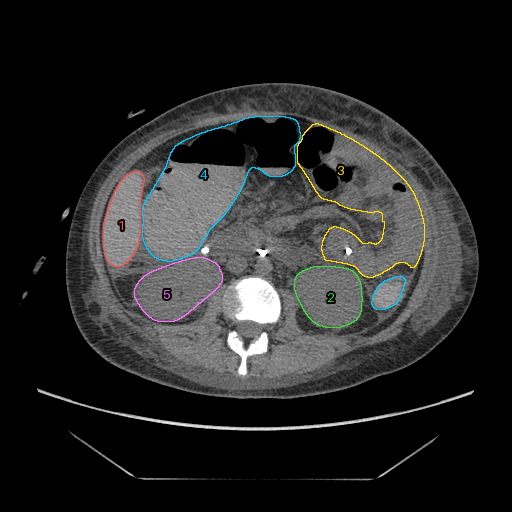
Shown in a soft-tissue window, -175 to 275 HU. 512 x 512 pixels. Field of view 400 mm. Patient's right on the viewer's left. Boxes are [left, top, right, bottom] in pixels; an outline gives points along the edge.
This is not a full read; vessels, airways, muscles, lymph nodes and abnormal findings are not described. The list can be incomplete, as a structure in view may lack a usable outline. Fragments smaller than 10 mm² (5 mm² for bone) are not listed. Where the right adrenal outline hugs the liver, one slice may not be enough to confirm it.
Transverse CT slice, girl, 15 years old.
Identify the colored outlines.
1: liver
2: left kidney
3: small intestine
4: large intestine
5: right kidney
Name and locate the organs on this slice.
[{"structure": "liver", "location": ["outline 134,171 139,171 144,177 140,197 139,240 131,258 123,265 114,266 107,261 104,254 103,223 116,187 127,174"]},
{"structure": "right kidney", "location": ["outline 195,257 207,258 219,266 222,274 219,286 177,320 157,321 149,317 134,297 134,288 138,281 153,270"]},
{"structure": "large intestine", "location": ["outline 254,116 285,116 297,121 300,138 294,146 293,169 282,176 269,176 252,167 228,210 194,253 172,261 154,257 142,238 142,207 174,146 201,132", "[371, 275, 405, 309]"]},
{"structure": "duodenum", "location": ["outline 237,222 247,222 277,238 313,247 318,261 289,267 275,257 264,257 249,253 220,256 205,256 202,254 202,246 214,230"]},
{"structure": "left kidney", "location": ["outline 313,266 348,268 357,275 361,284 362,301 361,311 356,320 340,327 325,327 316,324 307,316 296,296 294,279 299,272"]},
{"structure": "small intestine", "location": ["outline 315,123 363,145 389,164 409,185 424,223 423,246 414,267 399,262 378,275 367,277 352,265 324,259 321,245 329,228 343,228 363,243 375,244 382,237 384,222 378,211 350,209 321,198 315,191 297,163 297,145 304,132"]},
{"structure": "bones", "location": ["outline 232,332 236,334 236,337 241,342 242,347 245,350 263,333 267,337 266,349 261,353 252,354 246,358 245,373 243,374 241,374 238,371 242,358 230,347 228,343 228,336", "[236, 278, 279, 323]"]},
{"structure": "skin surface", "location": ["outline 277,82 325,88 360,100 402,126 433,157 459,195 477,245 477,278 463,315 436,346 413,363 347,389 306,397 238,399 202,395 161,385 114,365 95,351 82,335 68,298 66,250 70,215 86,184 111,150 149,120 205,94 237,86"]}]